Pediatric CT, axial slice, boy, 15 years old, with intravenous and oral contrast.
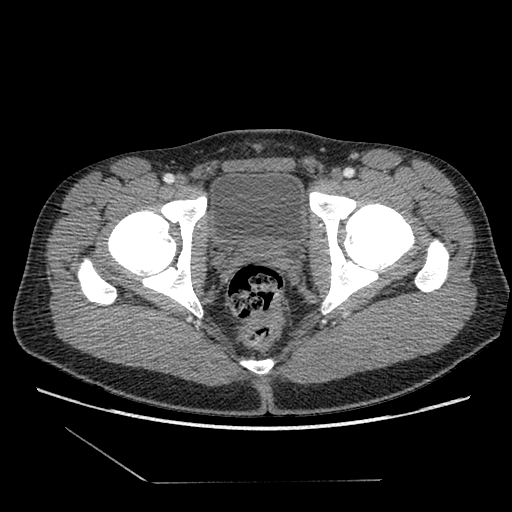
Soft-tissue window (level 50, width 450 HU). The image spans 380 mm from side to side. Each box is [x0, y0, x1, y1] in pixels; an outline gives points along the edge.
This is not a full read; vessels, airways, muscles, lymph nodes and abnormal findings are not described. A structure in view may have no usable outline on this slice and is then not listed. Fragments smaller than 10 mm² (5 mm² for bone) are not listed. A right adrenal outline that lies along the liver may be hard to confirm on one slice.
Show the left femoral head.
Outline 373,204 380,204 397,212 410,227 413,238 411,245 391,265 381,270 369,269 358,264 350,257 344,246 348,220 361,208; outline 434,241 439,241 443,245 449,256 447,261 447,270 443,283 439,287 430,291 422,291 416,285 415,278 426,263 429,247; 25.0 cm².
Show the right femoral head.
Outline 85,260 87,260 90,263 93,270 101,279 115,288 116,296 112,302 107,304 99,303 89,299 85,295 78,277 80,266; outline 140,211 149,211 164,219 167,222 167,233 175,242 175,250 168,264 160,271 145,276 137,275 126,269 113,257 108,246 110,234 118,223 128,215; 23.5 cm².
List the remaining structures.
- Urinary bladder: outline 229,173 286,174 301,181 305,194 307,238 300,250 255,250 210,243 212,183; 39.4 cm²
- Rectum: outline 248,262 270,266 278,270 285,280 285,328 277,343 262,355 245,349 234,336 223,295 227,277; 25.4 cm²
- Other bones: outline 201,196 205,198 206,207 205,212 193,228 190,254 191,285 202,310 202,314 198,316 169,296 146,287 142,283 142,279 160,272 168,265 175,269 182,250 180,225 177,222 168,222 163,218 161,216 162,207 175,200 191,200; outline 248,360 270,360 273,364 266,372 258,373 245,367 242,364 243,361; outline 313,192 343,196 356,202 354,213 348,219 346,217 339,221 337,242 347,261 351,259 358,265 377,272 376,279 350,294 344,301 326,313 323,311 323,302 330,288 331,261 325,224 310,208 310,195
- Skin surface: outline 265,128 298,130 336,140 408,148 439,158 457,170 483,207 497,258 509,284 509,297 494,340 454,369 414,391 361,409 297,419 221,419 151,407 76,379 23,349 14,333 14,304 38,216 50,195 65,179 91,164 121,154 173,148 221,132